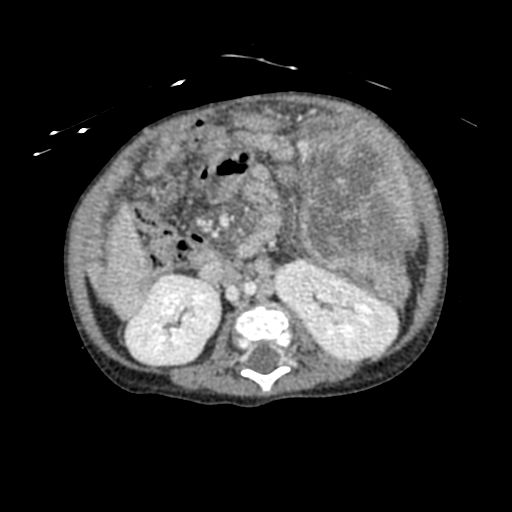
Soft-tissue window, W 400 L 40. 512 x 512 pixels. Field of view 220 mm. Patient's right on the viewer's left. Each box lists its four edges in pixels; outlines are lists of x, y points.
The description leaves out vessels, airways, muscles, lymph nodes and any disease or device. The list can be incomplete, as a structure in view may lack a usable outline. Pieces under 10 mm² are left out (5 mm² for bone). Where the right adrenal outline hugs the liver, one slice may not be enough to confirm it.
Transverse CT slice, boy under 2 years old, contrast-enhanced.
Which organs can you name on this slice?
Large bowel, small bowel, liver, right kidney, duodenum, left kidney and spleen.
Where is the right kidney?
Outline (165, 274) (182, 274) (211, 285) (219, 296) (221, 316) (216, 331) (207, 339) (196, 359) (182, 365) (150, 366) (133, 358) (124, 340) (124, 331) (130, 318) (140, 311) (152, 284); area 12.5 cm².
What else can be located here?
- Large bowel: outline (203, 115) (208, 118) (206, 125) (161, 151) (142, 157) (137, 163) (137, 168) (124, 179) (112, 195) (103, 216) (98, 240) (99, 260) (106, 285) (107, 300) (107, 306) (101, 306) (88, 277) (86, 245) (90, 222) (104, 187) (126, 158) (152, 144) (157, 138) (176, 126); outline (235, 109) (252, 112) (268, 118) (284, 118) (287, 121) (285, 126) (278, 132) (269, 133) (257, 132) (244, 128) (235, 129) (231, 127) (227, 122) (228, 113) (231, 110); outline (284, 162) (293, 162) (299, 168) (300, 179) (297, 183) (295, 195) (293, 197) (290, 193) (290, 190) (279, 181) (273, 171) (273, 169) (277, 165); area 8.6 cm²
- Small bowel: outline (211, 122) (256, 134) (284, 134) (292, 142) (294, 158) (271, 168) (271, 177) (282, 202) (279, 231) (263, 250) (244, 261) (241, 271) (223, 263) (213, 249) (205, 248) (190, 257) (188, 268) (176, 268) (157, 275) (146, 289) (144, 247) (132, 208) (123, 201) (107, 235) (104, 270) (100, 255) (101, 233) (115, 194) (137, 171) (141, 160) (165, 151) with a hole (183, 193) (208, 204) (238, 196) (258, 211) (260, 220) (238, 246) (237, 256) (224, 257) (219, 247) (195, 228) (188, 236) (181, 236) (176, 228) (161, 219) (163, 209); area 28.2 cm²
- Liver: outline (124, 203) (129, 206) (133, 217) (145, 261) (143, 297) (135, 314) (124, 321) (109, 305) (108, 286) (104, 276) (107, 270) (110, 231) (120, 207); area 6.5 cm²
- Duodenum: left=190, top=250, right=219, bottom=268
- Left kidney: outline (297, 259) (319, 266) (380, 300) (388, 301) (398, 318) (392, 342) (378, 353) (360, 360) (344, 359) (323, 350) (274, 287) (276, 269); area 14.3 cm²
- Spleen: outline (319, 113) (342, 118) (375, 139) (391, 154) (405, 178) (415, 207) (417, 230) (416, 240) (405, 254) (409, 292) (398, 307) (327, 268) (314, 259) (302, 243) (299, 234) (301, 145) (293, 127) (300, 118); area 30.8 cm²
- Bone: outline (258, 306) (263, 306) (266, 310) (278, 310) (286, 317) (287, 327) (281, 331) (282, 333) (287, 332) (289, 335) (289, 341) (286, 345) (279, 344) (274, 338) (249, 340) (247, 345) (244, 347) (240, 344) (240, 341) (243, 341) (246, 338) (236, 328) (237, 321) (243, 313) (253, 310); left=241, top=366, right=289, bottom=390
- Body surface (skin): outline (288, 90) (330, 94) (368, 108) (403, 138) (431, 176) (445, 217) (449, 253) (443, 305) (429, 342) (414, 362) (391, 379) (361, 391) (336, 396) (291, 398) (256, 406) (237, 406) (137, 393) (119, 386) (99, 368) (86, 350) (68, 304) (63, 270) (64, 239) (76, 202) (111, 156) (152, 122) (211, 102)